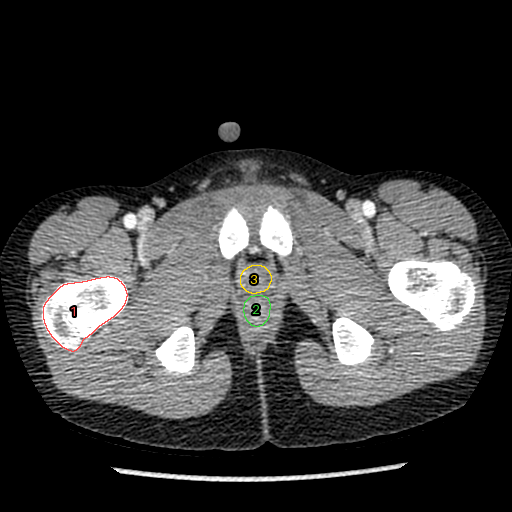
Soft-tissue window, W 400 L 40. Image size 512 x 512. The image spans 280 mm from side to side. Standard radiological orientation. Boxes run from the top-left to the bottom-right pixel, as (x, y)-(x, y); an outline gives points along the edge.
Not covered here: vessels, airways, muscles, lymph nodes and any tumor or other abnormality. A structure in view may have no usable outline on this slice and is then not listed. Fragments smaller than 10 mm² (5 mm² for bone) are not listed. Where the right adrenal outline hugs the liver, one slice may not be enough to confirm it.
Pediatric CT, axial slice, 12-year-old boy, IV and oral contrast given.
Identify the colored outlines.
1: right proximal femur
2: rectum
3: prostate
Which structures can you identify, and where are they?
Rectum: outline (254, 295) (265, 296) (268, 298) (270, 303) (269, 316) (267, 320) (262, 325) (259, 326) (251, 325) (246, 320) (243, 312) (244, 302) (250, 296)
Prostate: outline (251, 265) (261, 265) (269, 271) (271, 275) (271, 281) (268, 288) (264, 291) (251, 293) (246, 291) (241, 286) (240, 275) (244, 269)
Right proximal femur: outline (106, 276) (117, 278) (124, 285) (127, 293) (124, 305) (113, 317) (84, 338) (76, 350) (71, 351) (62, 347) (51, 336) (44, 323) (45, 302) (63, 284)
Left proximal femur: outline (408, 261) (449, 262) (470, 278) (473, 285) (473, 300) (456, 326) (450, 329) (440, 328) (434, 320) (403, 302) (392, 291) (389, 284) (392, 268) (398, 263)
Other bones: outline (182, 326) (190, 328) (193, 332) (194, 337) (194, 364) (189, 370) (189, 373) (167, 370) (161, 364) (161, 361) (156, 355) (156, 350) (178, 328); outline (232, 209) (235, 209) (245, 221) (245, 224) (248, 229) (248, 242) (247, 245) (230, 258) (227, 258) (221, 252) (218, 238) (224, 220); outline (270, 206) (282, 215) (288, 223) (291, 232) (292, 247) (290, 252) (285, 255) (281, 255) (276, 251) (265, 246) (260, 239) (259, 231) (261, 227) (262, 218) (267, 211) (268, 207); outline (340, 317) (346, 317) (361, 326) (373, 339) (373, 343) (370, 348) (370, 355) (362, 362) (356, 364) (345, 364) (342, 363) (337, 356) (332, 326) (334, 322)
Skin surface: outline (229, 126) (236, 131) (239, 142) (244, 146) (297, 152) (350, 173) (421, 170) (449, 176) (472, 189) (492, 210) (510, 234) (510, 299) (489, 359) (471, 393) (458, 408) (418, 427) (355, 443) (302, 449) (262, 447) (246, 451) (184, 451) (141, 445) (89, 431) (64, 419) (47, 403) (22, 359) (1, 298) (1, 245) (22, 217) (42, 200) (85, 186) (138, 186) (153, 182) (215, 150) (222, 142) (224, 129)